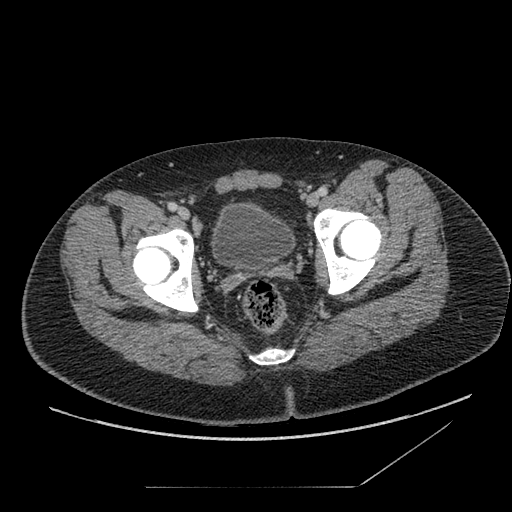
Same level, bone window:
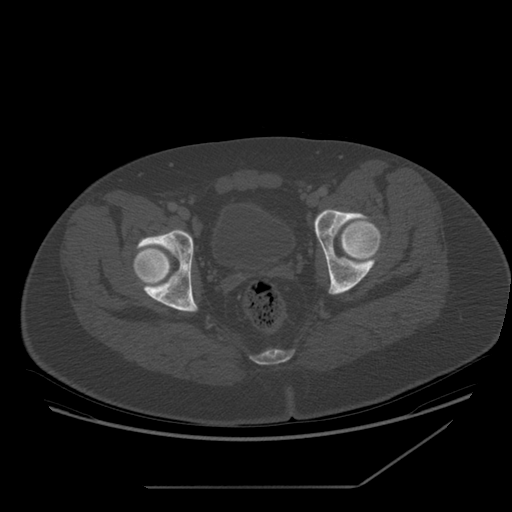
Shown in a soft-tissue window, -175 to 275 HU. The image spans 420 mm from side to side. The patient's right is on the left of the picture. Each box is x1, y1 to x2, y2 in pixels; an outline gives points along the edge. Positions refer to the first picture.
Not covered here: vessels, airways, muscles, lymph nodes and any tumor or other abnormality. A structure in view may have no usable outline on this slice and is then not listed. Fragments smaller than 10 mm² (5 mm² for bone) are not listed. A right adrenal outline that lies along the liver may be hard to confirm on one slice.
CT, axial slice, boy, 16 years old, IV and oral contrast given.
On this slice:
Urinary bladder: outline [236, 202, 255, 204, 285, 223, 295, 237, 291, 251, 279, 261, 261, 269, 234, 269, 219, 263, 212, 250, 214, 230, 222, 209]; 29.5 cm²
Rectum: x1=242 y1=279 x2=286 y2=335; 12.4 cm²
Right proximal femur: x1=133 y1=247 x2=169 y2=283; 7.0 cm²
Left femoral head: x1=340 y1=220 x2=381 y2=259; 8.5 cm²
Other bones: outline [174, 229, 183, 230, 193, 241, 191, 291, 197, 307, 194, 311, 182, 311, 165, 305, 150, 297, 144, 290, 147, 283, 166, 282, 178, 269, 179, 261, 163, 247, 150, 246, 141, 250, 138, 247, 138, 243, 148, 236, 162, 234]; x1=252 y1=349 x2=291 y2=363; outline [327, 209, 358, 212, 367, 218, 365, 220, 352, 221, 347, 225, 344, 224, 334, 237, 333, 248, 338, 257, 341, 256, 350, 260, 364, 260, 372, 256, 374, 258, 374, 262, 368, 272, 355, 285, 342, 293, 331, 293, 329, 291, 330, 279, 328, 269, 314, 230, 316, 217]
Skin surface: outline [269, 136, 336, 140, 369, 146, 404, 158, 451, 187, 485, 223, 510, 266, 510, 292, 493, 344, 453, 371, 379, 403, 313, 419, 294, 419, 253, 427, 195, 425, 117, 407, 75, 389, 37, 364, 22, 336, 24, 287, 42, 242, 78, 196, 108, 173, 157, 152, 195, 144]